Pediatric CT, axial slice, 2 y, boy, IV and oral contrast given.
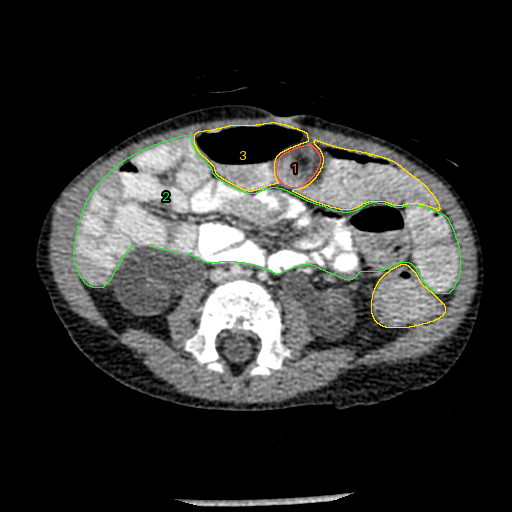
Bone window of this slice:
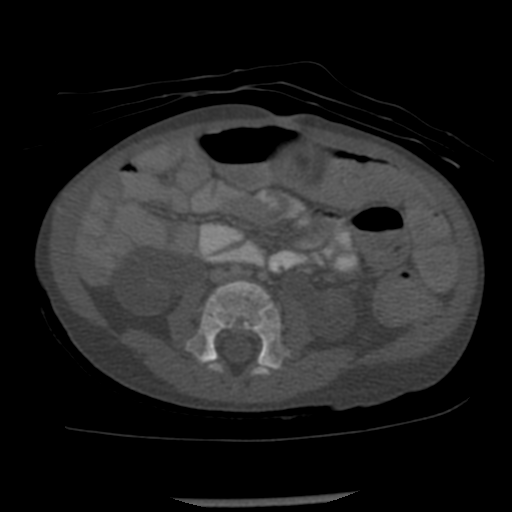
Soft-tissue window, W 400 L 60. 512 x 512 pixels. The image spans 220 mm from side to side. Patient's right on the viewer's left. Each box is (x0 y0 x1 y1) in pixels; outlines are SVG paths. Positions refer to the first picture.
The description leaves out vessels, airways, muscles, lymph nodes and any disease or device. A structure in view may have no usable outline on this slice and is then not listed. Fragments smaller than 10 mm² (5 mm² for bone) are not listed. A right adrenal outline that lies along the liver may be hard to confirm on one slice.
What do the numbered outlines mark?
1: stomach
2: small bowel
3: large bowel
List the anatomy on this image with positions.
Small bowel: outline M182 135L191 136L197 153L219 179L244 192L255 193L277 187L337 211L349 212L377 202L395 207L418 205L445 215L459 246L457 282L449 293H436L408 262H399L379 271H360L348 280L310 264L275 274L248 263L206 262L185 253L134 245L103 287L87 285L76 269L73 250L80 215L90 193L126 158Z
Large bowel: outline M270 122L302 130L307 133L308 141L281 152L274 162V174L278 183L256 190L242 189L218 176L214 167L199 153L194 144V134L198 131Z; outline M315 139L394 161L429 189L439 204V210L418 203L394 205L384 201H369L352 209H339L292 191L308 184L322 166L323 157L313 142Z; outline M400 264L408 265L416 273L421 283L444 304L445 312L442 316L433 321L409 327H385L374 320L371 313L374 288L386 272Z
Stomach: (275 144 320 187)
Left kidney: (356 330 372 345)
Bone: outline M236 280L260 286L278 311L281 325L279 342L285 351H289V355L282 358L279 368L269 367L268 374L251 373L259 365L257 358L262 347L261 338L251 329L225 327L215 335L214 348L218 356L216 360L222 371L210 369L206 362L201 363L186 349V342L200 328L208 298L218 287Z
Body surface (skin): outline M219 104L252 107L277 119L313 116L366 132L411 152L453 187L465 204L479 237L483 281L469 339L444 375L420 389L357 407L304 406L263 411L205 409L165 401L132 389L98 368L76 346L58 318L37 270L38 238L52 203L84 168L133 134L178 114Z